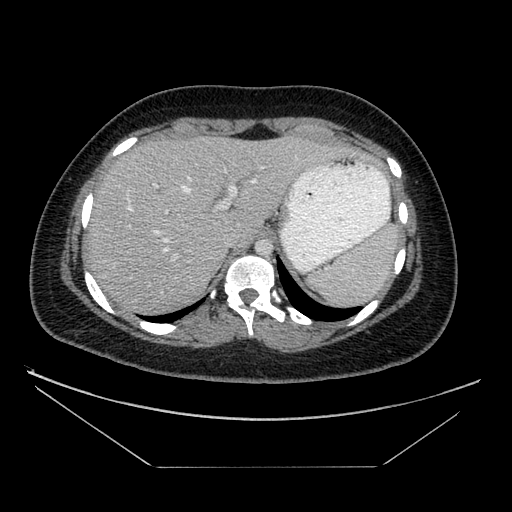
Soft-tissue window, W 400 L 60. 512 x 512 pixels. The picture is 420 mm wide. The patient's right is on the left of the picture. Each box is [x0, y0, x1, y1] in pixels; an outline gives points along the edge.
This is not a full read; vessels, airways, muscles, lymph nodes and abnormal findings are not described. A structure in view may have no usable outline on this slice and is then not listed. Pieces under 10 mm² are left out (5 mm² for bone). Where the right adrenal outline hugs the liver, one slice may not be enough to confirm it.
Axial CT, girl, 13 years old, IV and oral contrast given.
Anatomy:
[{"structure": "liver", "location": ["outline 193,136 250,141 296,136 326,145 351,146 377,158 385,171 356,157 326,159 304,168 288,185 273,215 231,246 205,290 195,300 165,313 129,311 106,294 87,262 85,243 94,197 110,166 127,151 150,141"]},
{"structure": "right lung", "location": ["outline 180,310 186,310 186,312 172,321 160,322 151,319 155,316 172,314"]},
{"structure": "spinal canal", "location": ["[240, 289, 257, 302]"]},
{"structure": "left lung", "location": ["outline 280,263 283,265 293,281 301,290 318,304 329,308 354,308 357,310 352,315 344,319 335,319 333,321 315,319 304,314 292,304 286,294 280,280 280,274 278,272 278,265"]},
{"structure": "stomach", "location": ["outline 338,159 364,162 384,173 390,193 389,219 355,245 300,273 280,243 278,218 282,201 303,171"]},
{"structure": "spleen", "location": ["outline 390,222 397,227 397,245 391,269 378,292 357,305 340,305 323,297 307,274 357,246"]},
{"structure": "skeleton", "location": ["outline 90,194 93,200 89,219 84,227 82,224 81,217 82,208 83,203", "outline 86,273 88,273 94,279 113,311 112,312 103,308 93,298 86,284", "outline 129,138 135,138 136,140 126,150 114,155 114,150 122,142", "[140, 321, 175, 334]", "outline 244,256 259,257 270,264 273,270 273,284 269,289 270,303 284,313 283,321 277,320 267,312 250,305 259,295 254,288 245,287 240,290 238,295 243,303 239,307 250,312 253,310 253,332 251,335 248,333 243,317 229,305 227,300 228,294 225,291 227,283 226,276 229,268 237,259", "outline 289,308 295,309 308,318 310,322 308,324 300,324 295,322 291,318 290,311 288,309", "outline 375,300 377,302 377,305 371,313 360,321 354,324 350,324 350,322 369,303", "outline 388,158 394,160 399,166 401,171 401,174 399,176 394,175 392,173 387,160", "[394, 249, 405, 273]", "[398, 202, 407, 223]"]},
{"structure": "outer skin contour", "location": ["outline 200,84 305,84 335,88 370,102 409,135 427,161 443,197 457,256 457,291 453,310 444,330 426,351 406,363 362,377 297,385 232,385 146,373 81,351 45,331 30,300 30,259 40,217 58,180 82,147 122,110 163,90"]}]